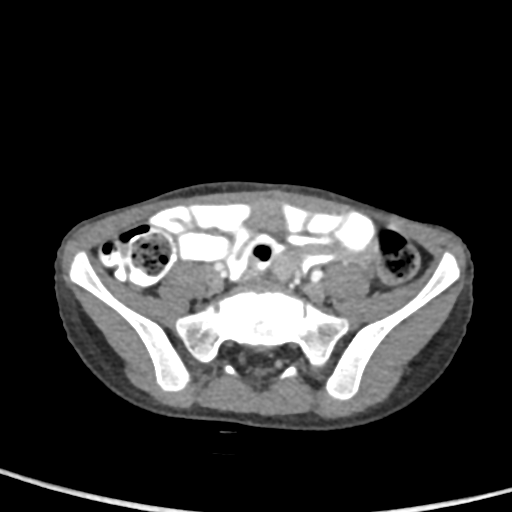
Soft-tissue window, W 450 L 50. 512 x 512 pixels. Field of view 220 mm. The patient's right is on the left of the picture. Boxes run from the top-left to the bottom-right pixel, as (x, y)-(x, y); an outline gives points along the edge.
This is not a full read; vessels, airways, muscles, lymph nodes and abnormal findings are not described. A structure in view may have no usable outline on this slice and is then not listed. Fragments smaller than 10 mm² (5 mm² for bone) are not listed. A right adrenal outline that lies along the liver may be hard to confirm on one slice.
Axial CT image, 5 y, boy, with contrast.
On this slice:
[{"structure": "small intestine", "location": ["outline (263, 197) (323, 211) (355, 210) (367, 216) (375, 223) (371, 267) (365, 269) (345, 262) (328, 262) (305, 273) (295, 271) (284, 283) (269, 271) (241, 282) (232, 282) (228, 278) (225, 261) (180, 259) (174, 235) (148, 222) (154, 213) (179, 204) (239, 203)"]},
{"structure": "large intestine", "location": ["outline (136, 223) (148, 224) (166, 231) (173, 237) (177, 250) (177, 258) (172, 267) (161, 278) (142, 288) (117, 281) (113, 268) (104, 267) (98, 257) (98, 248) (104, 240)", "(374, 224)-(420, 285)"]},
{"structure": "bones", "location": ["outline (80, 252) (85, 254) (102, 285) (114, 298) (161, 328) (188, 374) (188, 380) (181, 389) (176, 391) (163, 389) (157, 382) (149, 352) (134, 327) (115, 309) (71, 279) (71, 266) (75, 256)", "outline (250, 291) (280, 292) (293, 297) (304, 307) (309, 304) (324, 314) (345, 320) (347, 329) (321, 364) (313, 364) (294, 341) (264, 345) (225, 339) (209, 361) (197, 358) (179, 334) (176, 322) (210, 306) (217, 312) (220, 301)", "(226, 367)-(233, 373)", "(284, 368)-(295, 375)", "outline (446, 252) (455, 259) (459, 270) (457, 278) (398, 322) (383, 337) (369, 357) (355, 393) (347, 399) (332, 396) (326, 388) (327, 382) (357, 333) (366, 326) (401, 309) (415, 298) (428, 283)"]},
{"structure": "skin surface", "location": ["outline (220, 181) (320, 188) (454, 233) (466, 246) (473, 263) (473, 305) (463, 339) (434, 384) (415, 401) (385, 418) (333, 431) (277, 430) (167, 417) (136, 407) (104, 386) (81, 360) (62, 324) (54, 287) (54, 263) (60, 244) (76, 225) (97, 214) (178, 188)"]}]